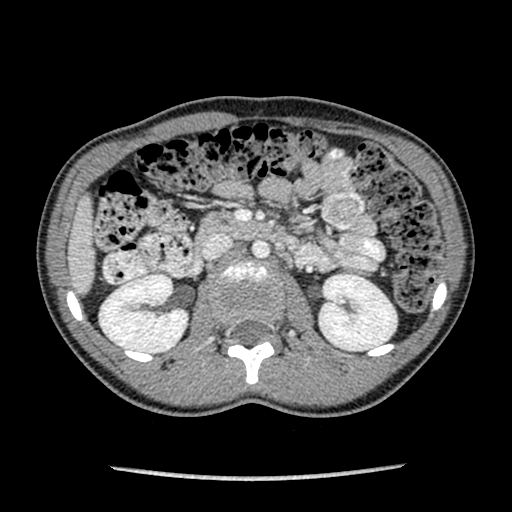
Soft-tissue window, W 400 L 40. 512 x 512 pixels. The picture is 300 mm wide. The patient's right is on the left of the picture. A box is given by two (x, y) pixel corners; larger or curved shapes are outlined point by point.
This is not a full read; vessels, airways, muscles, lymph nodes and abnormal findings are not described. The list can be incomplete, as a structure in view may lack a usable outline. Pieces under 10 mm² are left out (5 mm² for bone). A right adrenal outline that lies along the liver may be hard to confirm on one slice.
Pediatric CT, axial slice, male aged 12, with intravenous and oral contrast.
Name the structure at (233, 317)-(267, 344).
Vertebral canal.
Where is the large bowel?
Outline (119, 168) (130, 170) (146, 190) (190, 218) (188, 231) (194, 251) (187, 275) (176, 278) (163, 272) (153, 272) (117, 285) (105, 281) (101, 266) (106, 253) (97, 245) (94, 236) (99, 202) (94, 193) (98, 185); outline (258, 121) (294, 134) (311, 129) (325, 136) (328, 146) (321, 155) (302, 161) (287, 176) (268, 174) (250, 181) (225, 178) (204, 191) (183, 189) (153, 179) (133, 166) (136, 150) (146, 144) (165, 143) (173, 137) (193, 139) (221, 127) (253, 125); outline (364, 140) (380, 146) (412, 175) (422, 196) (431, 201) (435, 209) (443, 240) (443, 264) (426, 308) (421, 313) (409, 314) (396, 305) (392, 294) (395, 269) (392, 244) (371, 217) (365, 200) (346, 177) (355, 160) (356, 146).
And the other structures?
- Liver: (68, 191)-(95, 295)
- Pancreas: (203, 209)-(236, 226)
- Duodenum: outline (246, 221) (268, 223) (279, 228) (284, 232) (283, 240) (271, 242) (258, 237) (245, 240) (219, 231) (210, 233) (205, 238) (201, 248) (200, 253) (203, 260) (203, 266) (201, 270) (195, 275) (190, 272) (195, 252) (195, 235) (202, 223) (213, 227) (228, 228) (238, 222)
- Small bowel: outline (331, 147) (342, 148) (352, 158) (344, 178) (364, 202) (376, 226) (375, 237) (386, 250) (386, 257) (369, 276) (341, 272) (339, 267) (327, 273) (319, 273) (310, 264) (300, 270) (295, 267) (284, 242) (286, 235) (297, 238) (302, 244) (317, 238) (318, 227) (335, 240) (341, 236) (341, 230) (322, 217) (321, 193) (312, 200) (303, 200) (293, 193) (289, 203) (280, 203) (262, 199) (228, 199) (211, 192) (215, 184) (227, 179) (243, 180) (254, 190) (268, 176) (294, 182) (304, 176) (300, 168) (302, 163) (320, 162)
- Right kidney: outline (156, 273) (170, 278) (172, 291) (169, 295) (155, 299) (147, 308) (157, 314) (173, 309) (185, 310) (188, 313) (185, 331) (172, 348) (160, 353) (135, 351) (115, 344) (105, 335) (98, 321) (102, 303) (122, 284)
- Left kidney: outline (340, 273) (354, 274) (374, 284) (397, 312) (395, 332) (377, 347) (364, 351) (340, 349) (333, 346) (322, 333) (318, 325) (318, 315) (321, 305) (327, 301) (323, 286) (330, 276)
- Bone: (67, 292)-(82, 320); (125, 350)-(151, 362); outline (253, 260) (272, 266) (281, 279) (283, 324) (279, 329) (273, 330) (255, 321) (240, 321) (230, 325) (224, 334) (219, 335) (214, 330) (213, 321) (214, 284) (221, 273) (229, 271) (240, 263); outline (264, 342) (268, 342) (273, 348) (274, 352) (270, 356) (264, 358) (261, 361) (257, 372) (257, 381) (254, 383) (248, 383) (246, 381) (247, 374) (244, 362) (238, 357) (230, 356) (227, 352) (228, 349) (230, 346) (240, 345) (250, 350); (368, 344)-(393, 356); (433, 283)-(446, 309)
- Body surface (skin): outline (214, 96) (303, 96) (355, 108) (416, 135) (443, 160) (455, 178) (469, 214) (475, 248) (473, 275) (465, 303) (433, 354) (404, 384) (378, 404) (351, 415) (325, 419) (301, 417) (257, 404) (240, 405) (199, 417) (161, 415) (138, 407) (110, 390) (86, 368) (56, 328) (40, 287) (36, 241) (46, 198) (61, 168) (82, 146) (101, 134) (172, 106)